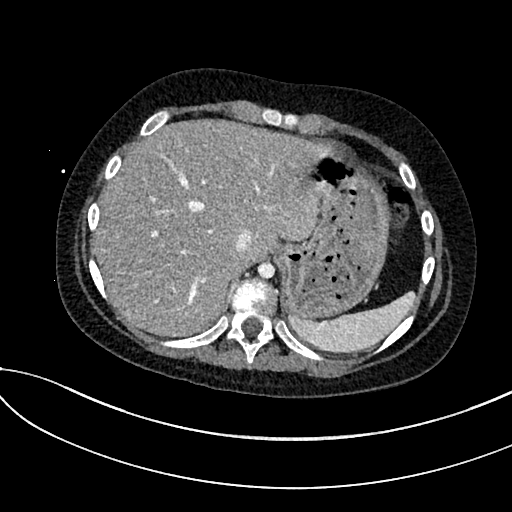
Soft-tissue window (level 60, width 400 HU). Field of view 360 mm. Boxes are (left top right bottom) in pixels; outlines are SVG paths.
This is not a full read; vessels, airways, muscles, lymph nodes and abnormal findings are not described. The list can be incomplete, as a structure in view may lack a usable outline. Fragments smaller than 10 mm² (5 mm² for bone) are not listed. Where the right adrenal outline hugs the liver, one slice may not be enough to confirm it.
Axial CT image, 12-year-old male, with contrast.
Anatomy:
| Label | Position |
|---|---|
| Liver | outline M204 119L226 120L328 146L306 170L307 178L320 193L319 213L308 237L279 238L269 254L231 279L222 308L208 328L185 337L161 335L127 320L110 299L94 250L101 213L99 199L135 144L168 124Z |
| Vertebral canal | outline M249 319L257 320L261 324L259 332L253 337H249L246 335L242 329L243 323Z |
| Stomach | outline M333 150L357 158L382 187L388 203L387 246L375 281L358 302L337 314L307 319L287 309L283 298L287 269L276 251L285 244H306L312 238L321 214L322 192L308 176V170Z |
| Spleen | outline M410 291L415 293V298L400 322L381 340L357 351H333L312 345L296 333L288 320L289 314L305 320L321 321L345 314L374 310Z |
| Large bowel | outline M391 184L398 185L405 190L410 204L409 218L403 235L397 249L393 252L390 250L389 246L391 210L387 195V189Z |
| Bone | outline M94 204L99 211V216L96 226L94 228H91L88 222V211L90 207Z; outline M91 261L95 263L99 270L103 283V293L99 290L92 278L90 272Z; outline M115 156L119 159L120 165L113 175L107 177L106 167L110 160Z; outline M161 113H164L166 115V119L164 122L152 132L143 134L141 131L145 123L153 116Z; outline M223 317L227 320L226 327L214 339L205 344L194 347H173L167 344L169 342L183 340L202 334L214 327Z; outline M246 283H261L264 287L265 296L263 299H259L252 304L255 314L249 315L240 324V328L243 333L241 340L245 344H255L258 342V335L263 329L264 325L261 319L262 317L266 318L270 322L272 335L270 339L257 349L251 361L248 360L243 345L237 339L229 337L228 335L232 328L231 323L236 313V309L233 305L234 295L237 290Z; (264 111 280 123); outline M280 321L284 323L289 333L296 340L316 354L318 358L313 359L307 357L291 348L281 337L276 329Z; (286 116 295 123); outline M409 317H411L412 321L407 330L389 345L381 349V346L388 336L404 320Z; outline M402 165H405L410 170L415 182V185L413 187L408 186L402 178L400 173V168Z; outline M425 212H428L433 220V229L430 233H427L422 227V215Z; outline M429 258L433 259V270L429 279L425 282L422 278V269L424 263Z |
| Body surface (skin) | outline M196 68L234 70L295 85L323 84L363 90L403 107L431 132L465 194L473 220L476 249L473 291L465 320L448 352L431 369L406 383L367 393L322 399H275L219 391L145 371L104 349L72 320L62 302L56 278V226L70 172L94 136L125 102L164 76Z |